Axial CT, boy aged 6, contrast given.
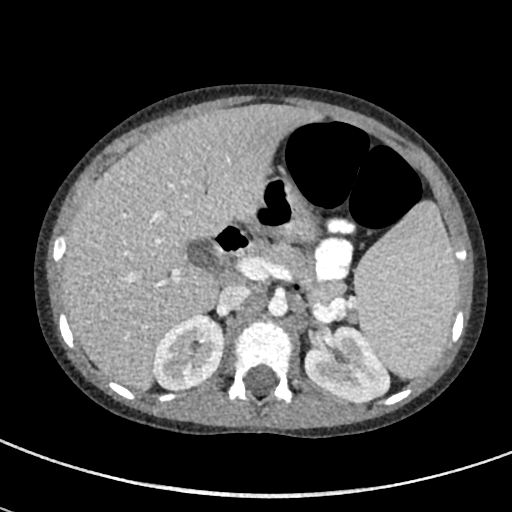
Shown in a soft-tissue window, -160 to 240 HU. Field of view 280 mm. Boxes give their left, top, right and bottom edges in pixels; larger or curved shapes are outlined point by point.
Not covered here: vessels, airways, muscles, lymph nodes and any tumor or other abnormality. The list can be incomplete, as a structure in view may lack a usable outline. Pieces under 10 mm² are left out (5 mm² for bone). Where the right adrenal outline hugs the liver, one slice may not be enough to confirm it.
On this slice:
Spinal canal: outline (257, 365) (265, 365) (273, 372) (273, 383) (269, 391) (265, 394) (257, 394) (251, 391) (246, 386) (244, 380) (248, 371) (252, 367)
Liver: outline (248, 105) (301, 107) (315, 110) (322, 116) (295, 125) (278, 140) (255, 206) (246, 221) (228, 220) (210, 236) (194, 236) (186, 243) (187, 261) (218, 283) (217, 299) (209, 311) (179, 321) (160, 336) (152, 358) (151, 385) (143, 390) (132, 389) (115, 380) (92, 360) (82, 346) (68, 312) (64, 270) (76, 220) (96, 182) (137, 145) (191, 118); 105.8 cm²
Gallbladder: outline (196, 238) (207, 239) (211, 242) (217, 255) (217, 269) (206, 270) (197, 266) (189, 260) (187, 255) (187, 246) (192, 240); 2.4 cm²
Spleen: outline (425, 199) (433, 201) (441, 215) (456, 269) (456, 297) (439, 353) (420, 374) (402, 378) (387, 368) (361, 331) (354, 274) (364, 254); 39.2 cm²
Stomach: outline (229, 222) (237, 223) (251, 240) (250, 245) (245, 250) (237, 254) (228, 254) (223, 252) (217, 247) (213, 241) (214, 233); outline (275, 176) (286, 178) (301, 201) (321, 218) (323, 230) (316, 243) (296, 244) (278, 241) (262, 235) (258, 230) (254, 221) (254, 212) (265, 182); 12.5 cm²
Pancreas: outline (260, 237) (268, 240) (271, 244) (277, 242) (298, 247) (303, 253) (309, 272) (319, 290) (325, 290) (340, 280) (346, 285) (346, 292) (327, 305) (318, 301) (311, 307) (298, 285) (292, 270) (287, 265) (276, 263) (260, 255) (251, 253) (250, 248) (252, 243); 6.3 cm²
Small intestine: outline (329, 217) (345, 218) (351, 221) (356, 226) (356, 232) (345, 234) (336, 233) (334, 235) (344, 238) (352, 244) (352, 255) (348, 274) (344, 278) (320, 284) (316, 278) (314, 256) (317, 245) (323, 239) (329, 237) (325, 228) (325, 221); 6.0 cm²
Large intestine: outline (328, 120) (342, 120) (362, 128) (369, 136) (369, 152) (376, 146) (389, 146) (420, 176) (421, 196) (390, 226) (371, 229) (359, 225) (348, 209) (349, 195) (338, 207) (323, 209) (309, 203) (296, 187) (283, 159) (285, 140) (302, 124); 30.7 cm²
Right kidney: outline (199, 315) (212, 318) (221, 330) (223, 348) (219, 363) (213, 373) (197, 385) (178, 390) (164, 387) (154, 374) (153, 362) (158, 343) (168, 330); 12.0 cm²
Left kidney: outline (341, 326) (349, 326) (358, 331) (385, 368) (389, 377) (389, 386) (383, 394) (367, 401) (350, 401) (324, 389) (308, 376) (304, 362) (307, 352) (312, 348) (331, 354) (337, 362) (346, 364) (348, 362) (333, 342) (333, 336); 12.2 cm²
Bones: left=54, top=240, right=65, bottom=259; left=60, top=316, right=71, bottom=345; left=111, top=383, right=131, bottom=397; outline (257, 323) (270, 323) (281, 329) (287, 336) (289, 353) (285, 378) (290, 393) (288, 400) (275, 394) (280, 378) (275, 370) (264, 362) (252, 365) (244, 372) (242, 376) (245, 390) (244, 396) (233, 398) (230, 396) (240, 358) (237, 350) (240, 338) (246, 329); left=387, top=391, right=408, bottom=403; left=452, top=315, right=462, bottom=339
Skin surface: outline (256, 83) (334, 90) (387, 110) (438, 152) (460, 182) (475, 211) (487, 261) (487, 301) (479, 337) (454, 380) (423, 408) (395, 423) (363, 433) (318, 439) (259, 433) (186, 435) (163, 431) (119, 417) (92, 400) (64, 372) (46, 343) (36, 309) (34, 258) (48, 206) (71, 169) (117, 124) (158, 100) (197, 88)